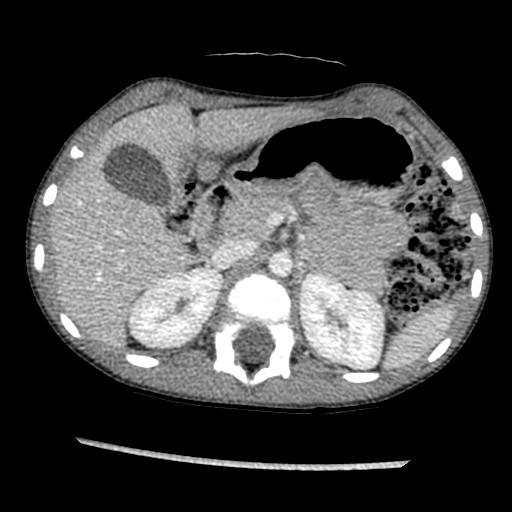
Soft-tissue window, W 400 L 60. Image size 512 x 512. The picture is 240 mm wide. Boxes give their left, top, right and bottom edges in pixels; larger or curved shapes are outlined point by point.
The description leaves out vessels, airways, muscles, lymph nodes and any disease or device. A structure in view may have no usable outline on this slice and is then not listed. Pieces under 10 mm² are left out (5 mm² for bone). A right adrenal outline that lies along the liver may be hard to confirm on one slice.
CT, axial slice, male, 5 years old.
Outlined structures:
- Liver: outline (302, 102) (313, 102) (321, 106) (323, 112) (281, 125) (236, 151) (205, 153) (193, 163) (180, 182) (174, 179) (166, 162) (155, 151) (132, 141) (114, 144) (101, 164) (105, 182) (125, 196) (154, 208) (163, 226) (192, 255) (188, 262) (148, 284) (130, 302) (125, 318) (126, 344) (113, 345) (96, 339) (69, 315) (60, 300) (52, 257) (53, 214) (69, 176) (105, 131) (136, 112) (166, 104) (228, 110)
- Gallbladder: outline (124, 144) (134, 144) (145, 149) (161, 163) (167, 174) (171, 189) (170, 197) (165, 203) (155, 205) (143, 203) (117, 189) (105, 179) (104, 162) (107, 156) (115, 148)
- Right kidney: outline (199, 267) (215, 270) (222, 277) (211, 313) (201, 329) (175, 347) (153, 347) (136, 339) (128, 326) (128, 315) (133, 302) (163, 278)
- Large intestine: outline (209, 155) (215, 156) (221, 161) (221, 175) (199, 197) (193, 214) (194, 235) (190, 242) (185, 243) (175, 237) (166, 227) (164, 223) (164, 211) (171, 198) (188, 179) (197, 161); outline (422, 155) (431, 157) (441, 166) (457, 192) (473, 237) (473, 262) (467, 292) (460, 301) (423, 309) (398, 329) (383, 304) (387, 288) (386, 262) (406, 251) (410, 245) (410, 229) (406, 218) (389, 202) (409, 184)
- Duodenum: left=195, top=181, right=239, bottom=255
- Stomach: outline (361, 114) (391, 124) (409, 139) (415, 149) (415, 169) (404, 187) (393, 195) (359, 196) (311, 179) (282, 189) (252, 190) (236, 185) (228, 178) (226, 171) (229, 166) (247, 160) (267, 137) (280, 129) (323, 118)
- Pancreas: outline (266, 193) (286, 193) (291, 195) (295, 202) (295, 209) (293, 211) (287, 211) (271, 208) (266, 212) (261, 222) (249, 235) (245, 237) (237, 236) (233, 232) (233, 228) (244, 204) (251, 197); outline (312, 226) (328, 230) (380, 260) (384, 271) (382, 293) (378, 294) (343, 283) (325, 271) (310, 267) (304, 260) (302, 241) (307, 230)
- Spinal canal: left=236, top=327, right=272, bottom=363
- Small intestine: outline (307, 183) (322, 184) (353, 197) (386, 203) (405, 221) (408, 230) (407, 247) (399, 254) (385, 258) (353, 239) (319, 224) (295, 197) (296, 190)
- Left kidney: outline (309, 273) (324, 274) (349, 290) (365, 290) (379, 300) (383, 309) (384, 333) (381, 355) (373, 367) (356, 369) (340, 365) (324, 358) (312, 347) (302, 328) (299, 307) (302, 283)
- Spleen: outline (448, 305) (453, 306) (454, 315) (444, 332) (422, 355) (400, 366) (384, 366) (384, 360) (391, 345) (401, 331) (414, 318) (432, 308)
- Bones: left=34, top=244, right=44, bottom=270; left=43, top=184, right=57, bottom=205; left=61, top=314, right=80, bottom=337; left=70, top=146, right=83, bottom=158; left=126, top=354, right=158, bottom=367; outline (252, 275) (274, 280) (285, 290) (290, 306) (288, 318) (284, 321) (294, 340) (288, 358) (289, 375) (285, 378) (281, 374) (274, 375) (253, 384) (245, 383) (228, 372) (217, 371) (214, 368) (217, 358) (216, 333) (222, 331) (224, 324) (237, 322) (241, 327) (233, 334) (234, 338) (231, 341) (234, 351) (233, 363) (245, 372) (249, 381) (269, 365) (270, 356) (276, 346) (271, 331) (259, 319) (236, 317) (228, 301) (236, 283); left=343, top=372, right=378, bottom=382; left=428, top=338, right=450, bottom=361; left=442, top=157, right=462, bottom=180; left=470, top=213, right=482, bottom=235; left=471, top=270, right=482, bottom=297
- Skin surface: outline (155, 77) (171, 77) (216, 88) (273, 96) (320, 94) (353, 84) (376, 83) (393, 87) (414, 100) (462, 154) (483, 198) (491, 227) (493, 257) (487, 296) (473, 329) (456, 354) (428, 379) (384, 401) (354, 408) (266, 411) (196, 405) (141, 391) (111, 379) (74, 353) (48, 323) (30, 286) (25, 254) (30, 206) (47, 168) (74, 130) (126, 87)